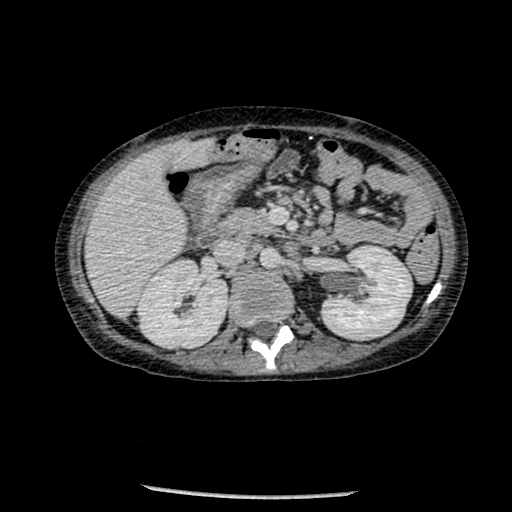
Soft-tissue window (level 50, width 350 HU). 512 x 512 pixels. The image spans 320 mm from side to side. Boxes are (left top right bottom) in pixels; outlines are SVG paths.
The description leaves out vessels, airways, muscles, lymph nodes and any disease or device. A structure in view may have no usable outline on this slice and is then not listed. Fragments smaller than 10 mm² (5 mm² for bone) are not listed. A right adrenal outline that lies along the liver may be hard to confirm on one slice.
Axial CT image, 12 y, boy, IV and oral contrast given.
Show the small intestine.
Outline M277 148L296 150L300 155L299 163L271 179H268L265 167L257 178L242 190L235 202L218 220L199 229L190 237L188 214L180 199L190 190L196 173L215 165L256 159Z; outline M376 161L382 162L388 171L417 180L425 189L433 207V216L415 232L412 241L404 248L367 240L345 243L334 229L336 210L388 225L404 224L402 200L392 193L372 189L366 182L356 188L354 197L347 203H341L335 195V187L343 178L365 172L368 165Z.
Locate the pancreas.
Outline M241 206L263 210L267 221L273 226L282 229L283 231L272 233L267 236H261L256 234L237 233L218 225V223L231 211Z.
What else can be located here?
Spinal canal: (254 318 277 339)
Liver: outline M211 136H215L209 150L211 163L195 168L169 169L162 174L165 187L186 218L183 247L147 277L129 316L120 318L113 315L96 296L85 264L86 233L100 198L116 175L143 154L167 143Z
Duodenum: (194 227 230 247); (299 235 336 246)
Large intestine: (164 170 192 197); (212 127 286 161); (311 137 360 185); (406 222 440 283)
Right kidney: outline M179 258L193 260L198 272L175 306L178 314L189 311L209 280H222L227 287V300L217 332L207 342L191 349L162 347L147 337L139 326L137 304L147 282L158 269Z
Left kidney: outline M360 245H375L391 252L408 270L414 286L405 313L395 328L379 337L356 340L343 337L325 326L321 318V307L330 296L365 292V272L346 259L348 253Z
Bones: outline M285 325L289 328L293 337L288 342L282 345L274 356V367L268 368L266 366L267 360L258 351L252 349L251 343L254 340H257L265 344L269 349L276 339L280 328Z; (427 283 441 302)
Skin surface: outline M224 106H292L357 118L399 136L440 172L463 215L467 233V269L449 321L425 351L388 369L337 379L198 381L155 375L115 363L98 354L85 341L66 308L54 265L56 233L72 194L98 162L128 140L180 116Z